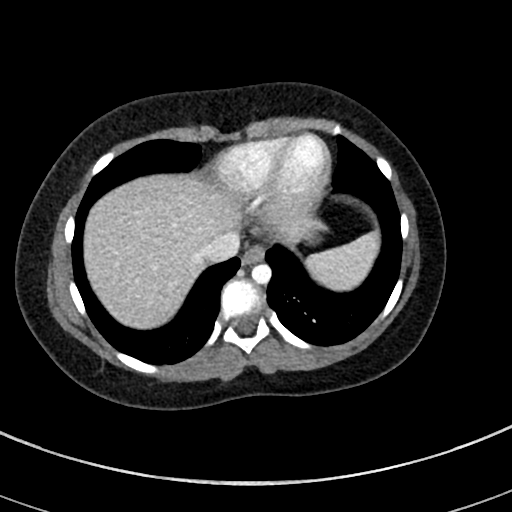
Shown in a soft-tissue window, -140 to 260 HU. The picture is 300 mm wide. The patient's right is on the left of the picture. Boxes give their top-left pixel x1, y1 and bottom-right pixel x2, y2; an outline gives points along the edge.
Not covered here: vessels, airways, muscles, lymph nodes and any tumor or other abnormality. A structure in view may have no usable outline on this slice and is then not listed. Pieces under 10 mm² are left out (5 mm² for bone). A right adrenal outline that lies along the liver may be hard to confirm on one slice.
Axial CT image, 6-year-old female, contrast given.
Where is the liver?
Outline [198, 172, 241, 207, 239, 249, 227, 259, 206, 266, 164, 324, 140, 329, 121, 323, 100, 301, 86, 274, 83, 240, 90, 209, 103, 196, 134, 179]; outline [308, 215, 317, 218, 328, 228, 328, 230, 322, 231, 319, 229, 311, 229, 303, 236, 298, 243, 294, 244, 277, 238, 262, 227, 279, 226, 298, 220].
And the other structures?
Right lung: outline [154, 140, 194, 144, 199, 147, 200, 156, 185, 171, 142, 173, 103, 192, 89, 206, 83, 221, 81, 262, 89, 289, 107, 315, 129, 330, 151, 332, 165, 328, 177, 318, 194, 285, 209, 268, 233, 258, 239, 261, 235, 272, 221, 285, 219, 308, 209, 336, 196, 351, 172, 363, 143, 361, 115, 347, 100, 332, 90, 318, 76, 284, 72, 259, 76, 215, 92, 179, 123, 154]
Heart: outline [303, 132, 313, 132, 324, 142, 331, 163, 324, 191, 301, 217, 275, 225, 264, 223, 221, 190, 207, 174, 210, 159, 227, 146]
Vertebral canal: outline [243, 314, 250, 314, 254, 316, 256, 319, 256, 328, 250, 334, 242, 334, 238, 332, 236, 329, 236, 319]
Esophagus: outline [258, 244, 263, 247, 262, 260, 256, 263, 242, 263, 242, 256, 244, 253, 251, 246]
Left lung: outline [340, 137, 373, 162, 389, 183, 399, 213, 401, 257, 395, 284, 371, 322, 346, 341, 322, 345, 293, 333, 270, 306, 268, 285, 272, 279, 272, 268, 266, 260, 266, 253, 275, 246, 284, 249, 295, 258, 313, 285, 333, 294, 356, 291, 372, 273, 384, 244, 382, 225, 368, 201, 352, 191, 334, 187]
Stomach: x1=303 y1=231 x2=323 y2=247
Spleen: outline [372, 231, 379, 236, 377, 252, 370, 268, 358, 284, 345, 290, 333, 290, 320, 284, 312, 277, 307, 268, 309, 255, 349, 243]
Bone: x1=65 y1=218 x2=73 y2=241; x1=70 y1=283 x2=84 y2=313; x1=93 y1=153 x2=113 y2=173; outline [118, 354, 134, 358, 154, 367, 155, 370, 152, 372, 137, 370, 125, 364, 118, 357]; x1=208 y1=322 x2=220 y2=343; outline [242, 280, 251, 284, 252, 288, 255, 291, 255, 294, 258, 297, 248, 311, 230, 315, 226, 318, 224, 316, 223, 311, 224, 290, 232, 282]; outline [261, 319, 263, 319, 265, 322, 268, 328, 268, 332, 255, 344, 248, 353, 237, 344, 231, 341, 226, 341, 224, 339, 224, 335, 228, 328, 230, 327, 241, 339, 253, 338, 257, 333, 258, 324]; outline [272, 313, 275, 314, 277, 320, 289, 332, 304, 342, 308, 347, 299, 347, 287, 341, 270, 321]; x1=334 y1=126 x2=339 y2=133; x1=377 y1=158 x2=391 y2=177; x1=384 y1=281 x2=401 y2=315; x1=401 y1=214 x2=408 y2=237
Body surface (skin): outline [280, 81, 318, 84, 354, 99, 392, 131, 427, 178, 441, 214, 446, 262, 439, 301, 422, 339, 400, 364, 382, 376, 328, 393, 256, 395, 196, 409, 161, 411, 121, 405, 88, 391, 61, 370, 45, 352, 26, 324, 16, 297, 14, 267, 18, 239, 28, 208, 42, 181, 65, 148, 88, 125, 122, 104, 165, 92]